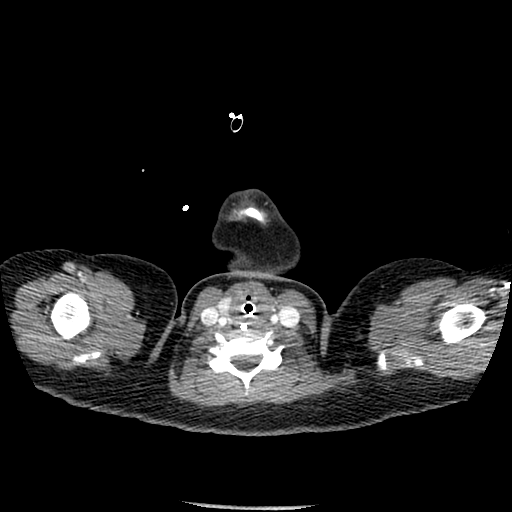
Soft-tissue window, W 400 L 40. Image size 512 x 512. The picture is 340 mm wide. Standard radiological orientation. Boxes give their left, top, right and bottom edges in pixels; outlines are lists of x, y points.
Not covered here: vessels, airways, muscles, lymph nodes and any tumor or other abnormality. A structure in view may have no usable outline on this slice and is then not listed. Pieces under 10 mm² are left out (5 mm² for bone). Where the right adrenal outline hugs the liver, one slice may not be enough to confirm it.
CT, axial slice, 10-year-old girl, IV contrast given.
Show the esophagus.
At left=234, top=322, right=254, bottom=332.
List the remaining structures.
- Spinal canal: left=235, top=355, right=254, bottom=371
- Bones: left=51, top=293, right=89, bottom=338; left=74, top=355, right=88, bottom=362; left=91, top=352, right=99, bottom=357; outline (268, 332) (271, 332) (268, 338) (271, 340) (271, 343) (266, 345) (267, 348) (273, 352) (279, 346) (282, 346) (279, 353) (281, 361) (275, 369) (261, 369) (251, 378) (247, 387) (239, 377) (227, 371) (216, 372) (210, 367) (210, 360) (217, 357) (210, 349) (220, 346) (220, 343) (216, 339) (216, 333) (221, 334) (226, 341) (229, 341) (238, 337) (249, 338) (251, 336) (246, 335) (247, 333) (253, 336) (263, 337) with a hole (238, 353) (261, 354) (263, 357) (260, 363) (251, 371) (241, 372) (229, 361) (232, 355); left=246, top=209, right=260, bottom=217; left=379, top=354, right=385, bottom=368; left=440, top=304, right=484, bottom=342
- Skin surface: outline (248, 189) (265, 194) (292, 229) (299, 244) (296, 276) (331, 307) (337, 306) (371, 271) (401, 259) (431, 258) (466, 270) (510, 265) (510, 298) (489, 360) (471, 392) (464, 399) (443, 407) (353, 429) (246, 436) (188, 431) (79, 407) (45, 392) (34, 382) (14, 339) (1, 296) (0, 266) (3, 261) (16, 254) (41, 249) (123, 254) (154, 264) (170, 277) (179, 290) (185, 291) (220, 269) (222, 257) (213, 240) (218, 214) (229, 196)